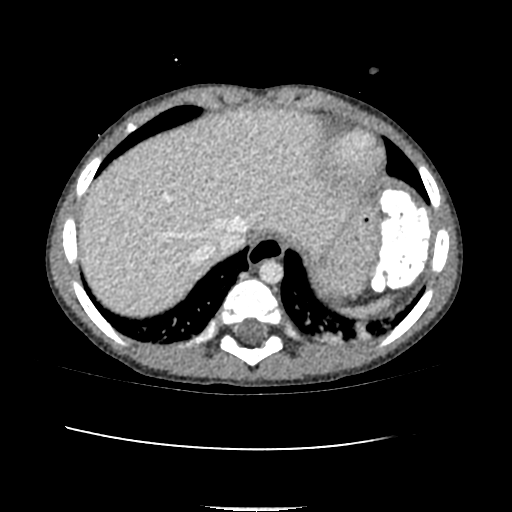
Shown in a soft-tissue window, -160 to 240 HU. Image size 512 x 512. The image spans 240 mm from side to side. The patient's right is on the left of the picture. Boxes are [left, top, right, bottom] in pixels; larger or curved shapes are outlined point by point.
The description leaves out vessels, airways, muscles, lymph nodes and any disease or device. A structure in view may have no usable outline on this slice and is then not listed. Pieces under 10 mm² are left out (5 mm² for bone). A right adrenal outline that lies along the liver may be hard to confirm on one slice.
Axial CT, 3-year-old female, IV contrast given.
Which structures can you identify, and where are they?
| Structure | Location |
|---|---|
| Liver | outline 243,109 291,110 316,117 324,132 312,157 313,181 326,196 339,200 356,198 356,201 314,260 286,235 268,227 251,227 245,230 245,240 236,250 218,258 169,306 142,316 114,311 95,294 82,264 81,222 93,186 114,162 136,146 209,117 |
| Right lung | outline 177,107 195,107 198,110 198,112 195,115 176,125 172,125 165,129 161,129 140,139 124,149 118,155 110,158 111,154 118,146 133,132 135,132 162,113; [148, 313, 170, 334]; outline 240,253 244,253 247,266 244,269 236,268 235,274 232,277 233,280 228,287 226,288 224,284 217,290 217,295 221,300 215,312 205,324 198,331 187,330 186,327 191,323 188,319 185,321 184,325 179,325 177,308 186,301 199,283 218,265 |
| Spinal canal | outline 247,319 256,319 263,326 263,337 256,343 246,343 242,341 238,335 238,328 240,324 |
| Esophagus | outline 265,238 276,239 281,244 282,253 278,257 265,259 260,263 253,265 248,261 248,253 251,247 257,241 |
| Left lung | outline 288,251 294,252 297,255 301,263 301,269 305,276 305,285 308,292 308,297 305,302 309,306 309,308 305,310 304,316 301,319 294,319 286,310 286,306 282,300 282,282 286,275 286,270 284,268 284,259; outline 387,141 389,141 399,150 417,171 419,179 423,186 423,194 410,182 396,174 391,173 388,170 388,150 386,148 |
| Stomach | outline 362,199 372,201 379,213 380,237 375,263 364,289 358,296 342,302 331,301 321,296 314,286 311,278 312,269 354,206 |
| Heart | outline 348,125 366,128 379,138 384,151 385,165 380,177 369,188 352,197 342,198 329,195 319,188 314,176 313,163 322,139 330,131 |
| Spleen | outline 392,292 399,292 400,294 387,307 373,315 364,317 352,317 345,315 330,306 358,306 |
| Large intestine | outline 386,187 403,190 423,207 429,219 430,237 427,256 416,279 405,287 380,292 372,288 371,279 381,248 378,195 |
| Bones | outline 69,219 73,221 76,231 76,256 71,262 66,257 63,247 63,229 66,221; outline 74,282 82,288 94,307 123,343 119,343 108,336 93,322 84,310 75,293 73,285; [77, 158, 99, 195]; [196, 322, 213, 341]; outline 226,336 229,336 233,339 236,345 241,348 262,348 265,345 265,343 273,336 279,339 282,346 277,351 266,356 252,365 232,353 224,350 221,347 222,339; outline 247,280 256,280 269,290 276,301 277,304 275,307 279,313 279,320 276,323 260,321 256,317 245,317 237,322 224,322 222,313 225,310 224,303 228,295 235,286; outline 430,290 430,300 420,316 401,335 389,343 382,345 382,342 407,316 420,299; [420, 167, 440, 207]; outline 440,230 444,230 447,233 449,244 445,263 443,267 439,271 437,271 433,268 432,261 436,236 |
| Skin surface | outline 207,83 250,87 304,84 334,90 383,113 424,154 441,179 457,216 462,248 461,274 455,296 445,313 409,348 374,369 326,383 251,388 192,385 155,379 134,371 98,347 66,315 48,280 46,244 54,211 72,173 95,142 130,110 176,90 |